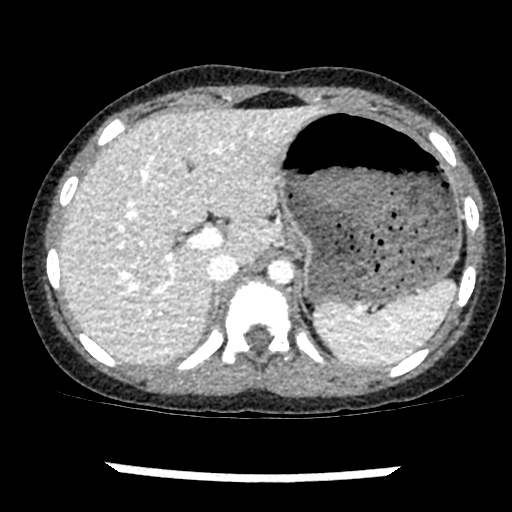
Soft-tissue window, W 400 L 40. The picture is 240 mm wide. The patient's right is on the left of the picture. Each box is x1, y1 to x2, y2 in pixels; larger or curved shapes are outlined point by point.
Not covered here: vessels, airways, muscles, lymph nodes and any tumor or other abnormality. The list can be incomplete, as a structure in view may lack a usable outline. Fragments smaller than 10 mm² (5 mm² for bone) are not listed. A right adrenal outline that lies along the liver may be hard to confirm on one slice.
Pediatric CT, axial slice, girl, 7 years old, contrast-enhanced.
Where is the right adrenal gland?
At x1=210 y1=283 x2=219 y2=321.
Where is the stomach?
Outline [340, 110, 378, 118, 399, 127, 429, 148, 450, 174, 459, 203, 460, 252, 449, 271, 423, 291, 359, 308, 339, 302, 311, 303, 306, 297, 306, 246, 282, 204, 277, 164, 286, 141, 301, 124, 314, 116].
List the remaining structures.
Spinal canal: x1=250 y1=329 x2=269 y2=348
Liver: outline [298, 106, 317, 106, 321, 110, 300, 122, 277, 154, 275, 194, 282, 222, 280, 243, 242, 266, 229, 279, 216, 280, 211, 284, 205, 324, 198, 343, 189, 352, 177, 359, 150, 365, 125, 361, 110, 353, 75, 314, 62, 272, 61, 252, 66, 219, 78, 188, 95, 162, 123, 134, 155, 114]
Spleen: outline [448, 278, 454, 281, 455, 291, 443, 319, 419, 348, 393, 363, 366, 365, 342, 361, 329, 351, 314, 328, 314, 316, 323, 308, 345, 306, 355, 314, 375, 316]
Left adrenal gland: outline [300, 282, 302, 283, 300, 288, 302, 302, 305, 309, 311, 317, 310, 319, 305, 315, 299, 300, 298, 288]
Skeleton: x1=46 y1=250 x2=59 y2=286; x1=60 y1=177 x2=77 y2=204; x1=80 y1=334 x2=113 y2=365; x1=99 y1=120 x2=123 y2=144; outline [215, 330, 220, 333, 223, 338, 218, 348, 197, 365, 188, 369, 182, 369, 180, 365, 199, 348]; outline [250, 282, 264, 284, 277, 290, 283, 296, 287, 305, 289, 322, 286, 335, 288, 347, 284, 351, 272, 350, 270, 344, 273, 336, 269, 328, 263, 323, 254, 323, 243, 335, 248, 348, 245, 351, 236, 352, 233, 361, 227, 362, 223, 359, 223, 355, 228, 338, 226, 319, 230, 304, 238, 289]; x1=297 y1=333 x2=320 y2=360; x1=391 y1=350 x2=426 y2=375; x1=430 y1=133 x2=455 y2=164; x1=458 y1=268 x2=475 y2=304; x1=464 y1=198 x2=478 y2=229
Outer skin contour: outline [207, 64, 268, 70, 318, 66, 366, 70, 415, 92, 439, 110, 462, 134, 481, 162, 495, 192, 508, 247, 508, 272, 486, 337, 469, 363, 450, 381, 426, 395, 404, 402, 290, 418, 261, 413, 196, 413, 125, 403, 87, 389, 55, 362, 34, 325, 22, 281, 26, 226, 44, 178, 72, 138, 108, 104, 163, 74]